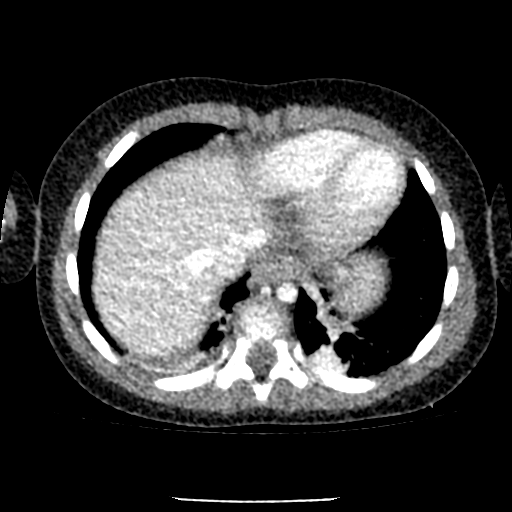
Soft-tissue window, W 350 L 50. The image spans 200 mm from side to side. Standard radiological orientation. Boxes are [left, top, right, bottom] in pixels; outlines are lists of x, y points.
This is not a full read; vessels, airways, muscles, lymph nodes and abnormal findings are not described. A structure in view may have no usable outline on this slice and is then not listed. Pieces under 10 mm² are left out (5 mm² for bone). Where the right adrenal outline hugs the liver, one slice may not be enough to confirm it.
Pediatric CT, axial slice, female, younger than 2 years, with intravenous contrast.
Structures:
[{"structure": "vertebral canal", "location": ["[247, 341, 276, 372]"]},
{"structure": "right lung", "location": ["outline 185,123 208,124 220,129 198,146 176,153 152,166 123,187 111,201 93,236 88,306 80,281 78,253 82,229 94,193 110,169 133,146 162,128", "[205, 326, 220, 345]", "[222, 281, 247, 311]"]},
{"structure": "left lung", "location": ["outline 411,172 417,175 439,221 445,252 445,277 437,313 423,336 400,359 375,370 363,359 358,360 353,351 344,355 337,347 344,335 362,342 371,353 375,347 376,342 363,333 363,328 383,315 398,292 397,262 400,258 383,234 402,204"]},
{"structure": "heart", "location": ["outline 312,129 365,136 387,146 403,162 405,181 394,211 349,253 323,249 305,240 276,212 256,183 254,161 261,150 286,136"]},
{"structure": "esophagus", "location": ["[261, 254, 298, 282]"]},
{"structure": "liver", "location": ["outline 220,132 233,136 245,146 259,193 302,240 315,248 342,255 373,248 383,260 387,280 380,285 366,275 356,275 340,283 307,255 277,247 223,288 215,315 191,352 175,361 136,356 111,336 95,306 92,276 98,232 115,200 130,185 164,162 195,152"]},
{"structure": "spleen", "location": ["[337, 277, 380, 313]"]},
{"structure": "bone", "location": ["[66, 254, 78, 293]", "[74, 192, 89, 230]", "outline 85,321 89,322 107,343 111,353 117,360 115,363 103,356 90,341 84,331 83,323", "[105, 132, 136, 167]", "outline 246,315 249,318 262,318 264,322 271,324 271,327 275,330 275,333 269,339 260,336 247,349 245,363 252,371 253,377 251,379 235,379 225,389 216,384 215,373 209,381 185,390 165,390 155,384 159,379 190,374 212,365 214,372 216,373 221,370 232,356 237,340 241,337 247,339 251,336 246,330 246,327 250,325 246,321", "[253, 382, 271, 400]", "outline 277,339 283,340 287,343 287,351 290,357 298,368 306,375 308,380 303,387 300,388 294,385 285,377 277,377 273,380 270,378 269,373 278,361 277,350 273,345 273,342", "[294, 345, 303, 361]", "outline 313,368 318,368 334,374 340,374 348,378 366,379 374,382 375,384 370,389 358,393 350,393 336,390 326,385 322,379 313,371", "[409, 324, 441, 362]", "[415, 160, 434, 193]", "[441, 212, 454, 248]", "[444, 267, 458, 304]"]},
{"structure": "body surface (skin)", "location": ["outline 181,77 255,83 310,78 369,82 418,102 456,137 486,184 510,207 507,212 511,272 510,285 499,300 490,341 474,368 452,391 423,409 388,418 316,426 193,428 119,411 97,399 74,379 48,339 33,291 24,283 1,280 0,229 5,207 1,207 1,203 16,186 37,178 74,128 102,103 136,86"]}]